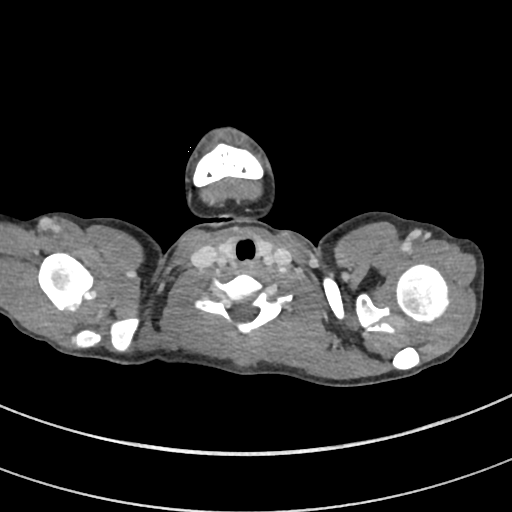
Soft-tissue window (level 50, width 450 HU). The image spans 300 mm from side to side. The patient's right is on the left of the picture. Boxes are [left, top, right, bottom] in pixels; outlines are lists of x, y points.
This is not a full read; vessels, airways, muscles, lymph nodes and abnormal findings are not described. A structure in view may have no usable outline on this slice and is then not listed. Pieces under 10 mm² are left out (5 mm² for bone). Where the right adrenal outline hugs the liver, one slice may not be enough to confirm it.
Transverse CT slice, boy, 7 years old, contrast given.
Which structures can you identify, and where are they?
Spinal canal at [232, 304, 254, 320]. The esophagus is at [239, 262, 259, 273]. Bones: [38, 253, 94, 310]; [75, 330, 100, 346]; [111, 318, 137, 350]; [193, 144, 262, 186]; outline 205,299 213,302 221,302 226,300 223,304 224,309 229,318 228,319 221,314 205,311 196,306 196,303 198,301 203,301; outline 242,274 248,275 253,278 261,285 261,287 238,299 232,299 225,291 220,289 214,282 216,280 221,284 224,284; outline 262,293 266,294 266,300 270,303 274,303 277,301 278,298 288,295 291,295 291,299 289,301 284,301 280,305 281,307 279,313 272,319 256,328 251,329 248,332 241,331 238,327 239,324 249,323 253,321 259,314 260,308 254,305 253,303; outline 327,278 331,279 336,284 339,290 343,308 343,316 341,318 339,318 334,313 325,294 324,280; outline 362,294 365,294 377,308 386,307 389,311 387,315 382,316 377,321 371,323 370,325 373,327 375,325 379,326 383,323 386,323 393,329 392,332 368,330 361,324 356,311 356,301 358,297; [393, 347, 419, 369]; [396, 264, 448, 321]. Skin surface: outline 219,126 243,132 267,157 274,179 269,219 276,226 315,239 360,214 385,212 434,225 473,243 483,259 483,297 479,319 465,344 447,360 409,377 359,387 333,387 286,375 241,374 190,363 154,361 120,364 71,355 27,335 1,316 1,214 31,218 61,212 86,218 118,219 140,228 162,245 170,244 194,220 185,194 188,160 202,137.